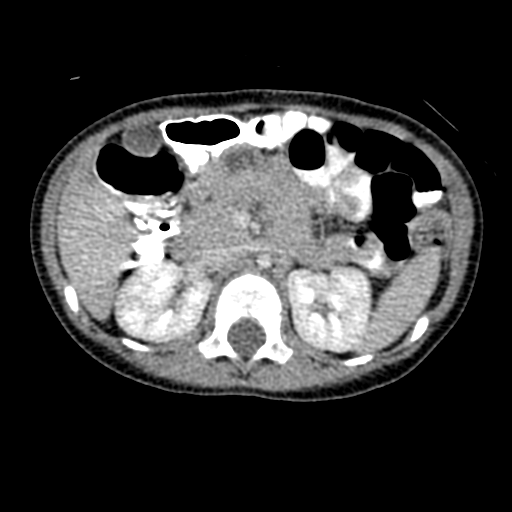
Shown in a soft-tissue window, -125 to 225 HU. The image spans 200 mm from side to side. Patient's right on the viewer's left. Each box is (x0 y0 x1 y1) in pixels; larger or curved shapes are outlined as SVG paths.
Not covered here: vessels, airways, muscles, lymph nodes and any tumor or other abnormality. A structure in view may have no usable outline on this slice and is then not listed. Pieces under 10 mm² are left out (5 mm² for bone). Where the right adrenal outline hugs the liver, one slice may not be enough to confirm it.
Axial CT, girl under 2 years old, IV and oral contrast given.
Outlined structures:
- Liver: outline M92 147L90 167L94 177L122 202L137 230L120 265L113 301L103 319L91 314L68 277L62 264L57 235L62 192L78 162Z; 12.3 cm²
- Large intestine: outline M278 110L320 116L330 120L331 125L325 132L304 125L274 148L234 143L217 157L207 160L185 184L179 227L169 242L168 255L124 272L122 266L140 230L124 201L95 174L93 159L97 149L104 142L115 140L132 154L149 157L162 144L164 135L160 124L163 122L216 113L245 120Z; (410 208 452 256); 21.6 cm²
- Right kidney: outline M162 260L174 262L183 271L173 286L168 308H172L184 289L199 278H209L212 289L203 314L192 329L168 341L152 342L134 337L121 328L116 319L115 301L121 285L130 274L145 264Z; 8.6 cm²
- Gallbladder: (123 123 161 155); 1.6 cm²
- Duodenum: outline M198 208H204L207 211L201 243L197 251L190 259L184 261L177 259L172 255L171 252L174 241L190 212Z; (266 210 294 240); 2.9 cm²
- Small intestine: outline M336 122L378 128L414 142L430 156L443 180V197L419 210L409 222L407 238L411 254L391 273L376 277L343 262L326 269L299 262L287 246L296 230V223L291 212L284 207L276 206L264 214H253L232 203L216 201L184 211L189 181L204 164L217 160L228 149L244 144L271 151L282 147L306 128L326 135Z; 36.5 cm²
- Pancreas: (202 204 247 249); 2.1 cm²
- Spinal canal: (228 321 263 352)
- Left kidney: outline M341 265L353 266L366 275L371 301L367 325L357 345L349 351L337 353L312 346L296 333L288 275L302 268L328 274Z; 9.1 cm²
- Spleen: outline M429 250L438 251L441 266L435 287L423 309L411 325L389 345L376 351L357 353L384 289L414 257Z; 6.3 cm²
- Bones: (64 286 77 311); (123 339 147 350); outline M246 274L266 280L273 286L279 298L280 337L285 346L292 351L283 363L269 357L254 359L257 351L266 342V332L259 321L250 314L239 317L227 330L226 339L236 355L234 357L224 354L206 357L198 347L214 331L216 308L223 289L232 280Z; (345 355 371 365); (411 317 427 340)
- Skin surface: outline M249 88L333 93L402 113L441 138L471 174L483 219L481 255L471 294L458 320L438 345L411 371L387 385L350 397L314 402L193 395L162 390L124 377L90 356L67 333L44 295L32 259L29 223L36 187L57 152L81 130L128 104L169 94Z